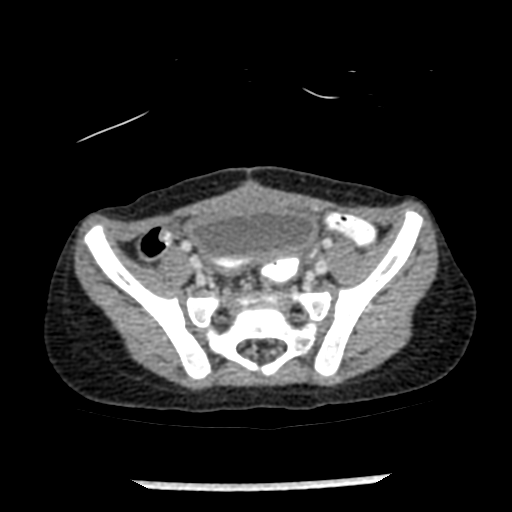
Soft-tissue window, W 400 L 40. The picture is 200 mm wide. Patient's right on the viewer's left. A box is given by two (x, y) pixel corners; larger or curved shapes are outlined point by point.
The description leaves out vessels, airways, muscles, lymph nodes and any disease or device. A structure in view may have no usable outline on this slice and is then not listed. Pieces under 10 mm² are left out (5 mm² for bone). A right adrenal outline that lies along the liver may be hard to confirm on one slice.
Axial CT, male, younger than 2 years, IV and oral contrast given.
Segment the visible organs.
The small intestine is at (136, 223)-(185, 261). Urinary bladder at outline (241, 204) (281, 206) (311, 214) (318, 221) (317, 236) (304, 251) (269, 257) (236, 273) (224, 274) (209, 263) (178, 224). Large intestine at (259, 254)-(302, 284); (323, 209)-(377, 246). The skeleton is at outline (98, 225) (101, 226) (105, 239) (117, 259) (138, 282) (156, 296) (177, 299) (183, 314) (184, 327) (202, 349) (209, 364) (210, 370) (202, 378) (193, 378) (186, 371) (164, 329) (98, 264) (84, 240) (86, 234); (186, 297)-(218, 327); outline (269, 308) (277, 310) (293, 330) (301, 330) (308, 324) (314, 324) (314, 339) (305, 352) (291, 357) (273, 373) (267, 375) (261, 368) (275, 361) (287, 351) (288, 345) (282, 339) (277, 337) (246, 338) (236, 344) (236, 352) (253, 362) (257, 366) (255, 370) (248, 369) (229, 359) (210, 346) (207, 335) (210, 330) (219, 336) (225, 334) (232, 327) (237, 316) (244, 310); outline (326, 291) (331, 298) (329, 301) (330, 304) (326, 314) (320, 320) (311, 319) (310, 314) (303, 304) (293, 297) (294, 294) (299, 295) (308, 292) (320, 293); outline (408, 211) (415, 212) (422, 219) (409, 255) (397, 272) (370, 299) (357, 318) (336, 370) (330, 375) (321, 374) (315, 368) (316, 357) (333, 323) (340, 290) (359, 285) (377, 267) (395, 241). The outer skin contour is at outline (252, 166) (290, 168) (371, 186) (392, 194) (414, 196) (422, 201) (431, 211) (475, 298) (473, 331) (456, 365) (441, 378) (417, 389) (310, 409) (256, 407) (206, 412) (148, 409) (94, 401) (72, 389) (48, 357) (44, 342) (44, 315) (54, 269) (74, 227) (97, 210) (129, 204) (148, 192) (187, 178) (224, 168).